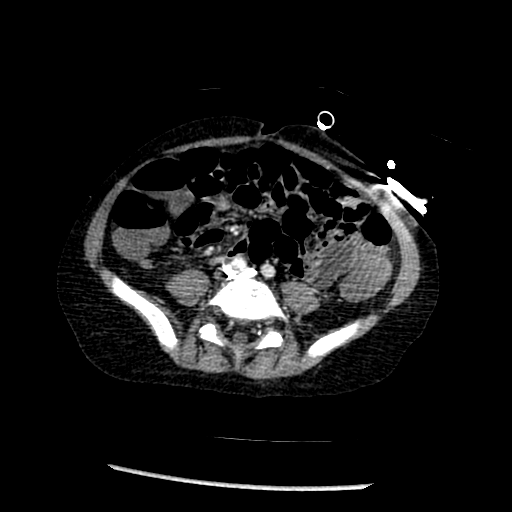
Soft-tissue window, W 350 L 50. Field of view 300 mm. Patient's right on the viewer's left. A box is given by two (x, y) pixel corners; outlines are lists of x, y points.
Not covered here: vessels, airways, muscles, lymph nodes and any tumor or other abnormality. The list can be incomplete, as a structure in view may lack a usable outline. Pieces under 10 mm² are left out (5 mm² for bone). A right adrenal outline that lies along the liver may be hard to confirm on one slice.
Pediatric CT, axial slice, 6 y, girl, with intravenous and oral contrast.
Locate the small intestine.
Outline (263, 141) (281, 144) (317, 161) (366, 196) (391, 226) (393, 241) (388, 250) (362, 250) (354, 264) (325, 289) (316, 289) (291, 277) (273, 258) (256, 266) (240, 256) (226, 259) (225, 252) (242, 232) (245, 221) (272, 214) (261, 208) (220, 213) (214, 220) (226, 234) (219, 244) (200, 249) (183, 247) (175, 238) (172, 225) (198, 200) (190, 181) (213, 175) (221, 165) (224, 152) (256, 146).
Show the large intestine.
Outline (199, 147) (218, 148) (218, 164) (210, 173) (187, 181) (194, 202) (167, 218) (169, 236) (161, 247) (149, 252) (153, 267) (146, 268) (134, 260) (120, 257) (111, 242) (109, 216) (124, 185) (147, 163) (165, 156) (179, 159) (183, 151); (339, 252)-(392, 303).
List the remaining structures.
- Bones: outline (115, 278) (120, 280) (138, 295) (153, 304) (163, 313) (176, 339) (176, 342) (172, 347) (166, 345) (159, 339) (150, 321) (135, 306) (115, 293) (113, 287); (199, 323)-(221, 344); (210, 277)-(283, 319); (258, 331)-(282, 348); outline (352, 324) (357, 324) (355, 331) (342, 342) (322, 354) (313, 356) (309, 353) (311, 346) (319, 339)
- Skin surface: outline (210, 116) (240, 116) (270, 131) (294, 124) (315, 124) (335, 134) (395, 192) (400, 202) (423, 225) (437, 254) (437, 300) (423, 330) (395, 368) (380, 381) (336, 395) (250, 397) (188, 386) (125, 381) (101, 371) (83, 353) (66, 320) (56, 289) (60, 256) (74, 221) (98, 187) (141, 146) (171, 128)